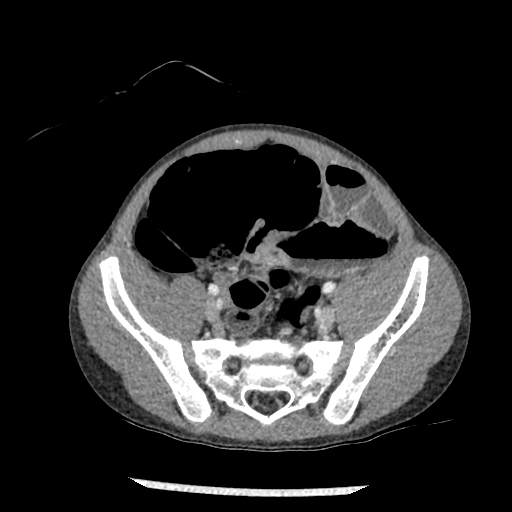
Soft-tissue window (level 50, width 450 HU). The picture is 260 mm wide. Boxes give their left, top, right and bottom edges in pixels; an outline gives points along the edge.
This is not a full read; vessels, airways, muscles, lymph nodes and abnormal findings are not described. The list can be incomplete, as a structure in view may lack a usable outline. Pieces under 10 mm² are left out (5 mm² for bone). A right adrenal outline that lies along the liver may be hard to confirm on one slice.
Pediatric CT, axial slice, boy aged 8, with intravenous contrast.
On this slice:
| Organ or tissue | Where |
|---|---|
| Large intestine | outline (266, 142) (295, 147) (318, 164) (322, 176) (322, 200) (315, 219) (293, 233) (270, 236) (254, 253) (227, 267) (165, 275) (145, 265) (134, 245) (134, 227) (144, 211) (152, 186) (162, 172) (185, 154) (245, 148); outline (264, 265) (290, 272) (291, 284) (284, 289) (273, 291) (268, 296) (259, 309) (257, 327) (251, 333) (233, 335) (224, 323) (226, 304) (214, 280) (214, 275) (219, 272) (238, 272); outline (310, 283) (318, 283) (321, 286) (321, 294) (314, 305) (307, 311) (304, 326) (301, 329) (297, 330) (287, 324) (274, 323) (274, 313) (280, 300) (286, 295) (298, 293) (307, 284); 59.2 cm² |
| Small intestine | outline (320, 160) (351, 166) (366, 176) (393, 219) (394, 227) (386, 254) (369, 267) (343, 275) (310, 273) (276, 263) (253, 263) (250, 258) (269, 239) (295, 234) (320, 215) (325, 196); 22.5 cm² |
| Bones | outline (110, 256) (117, 258) (124, 289) (144, 321) (157, 332) (181, 344) (188, 371) (204, 393) (211, 410) (203, 421) (188, 419) (147, 350) (110, 310) (105, 300) (99, 266); outline (325, 337) (328, 341) (342, 342) (339, 356) (329, 374) (329, 385) (316, 401) (308, 402) (269, 424) (263, 424) (219, 399) (206, 382) (207, 374) (196, 363) (192, 348) (193, 340) (220, 338) (233, 341) (238, 347) (254, 340) (278, 340) (297, 352) (306, 343) (322, 341) with a hole (275, 352) (288, 358) (293, 353) (305, 353) (313, 362) (313, 373) (305, 378) (284, 365) (258, 364) (244, 367) (232, 376) (222, 371) (222, 362) (230, 354) (242, 354) (251, 359) with a hole (248, 389) (285, 390) (290, 394) (290, 400) (269, 417) (264, 416) (246, 403) (244, 393); outline (422, 256) (428, 259) (428, 273) (424, 303) (419, 315) (390, 346) (363, 389) (349, 419) (339, 424) (330, 422) (324, 416) (324, 410) (331, 395) (345, 377) (355, 342) (374, 330) (387, 317) (404, 289) (414, 260) |
| Skin surface | outline (245, 123) (300, 128) (348, 150) (388, 183) (459, 270) (470, 307) (465, 353) (444, 392) (411, 420) (361, 441) (325, 449) (252, 451) (219, 448) (175, 439) (129, 422) (100, 398) (82, 372) (69, 333) (70, 295) (82, 264) (122, 202) (143, 176) (191, 139) (215, 128) |